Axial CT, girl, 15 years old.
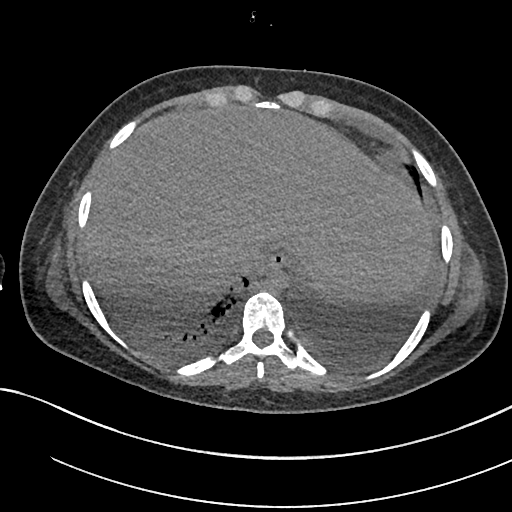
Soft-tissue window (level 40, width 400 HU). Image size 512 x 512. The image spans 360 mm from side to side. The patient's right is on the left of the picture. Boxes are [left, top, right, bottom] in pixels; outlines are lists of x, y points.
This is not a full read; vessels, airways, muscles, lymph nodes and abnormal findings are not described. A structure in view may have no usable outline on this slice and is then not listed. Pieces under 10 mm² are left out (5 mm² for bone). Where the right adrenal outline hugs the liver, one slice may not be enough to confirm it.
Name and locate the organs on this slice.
Spinal canal: [253, 329, 272, 348]. The esophagus is at [270, 251, 286, 268]. The liver is at outline 254,109 284,111 320,122 337,131 376,165 407,184 419,198 427,220 430,248 425,273 420,282 416,248 407,240 391,241 371,249 333,250 300,259 287,242 271,239 249,256 239,277 205,310 178,323 169,332 161,344 160,365 154,366 135,354 109,320 85,268 83,237 98,180 115,152 135,131 153,120 191,111. Spleen: outline 400,242 411,245 414,250 417,289 412,299 398,305 370,311 343,309 312,292 298,275 301,262 310,258 342,251 370,251. Bones at [78, 193, 91, 226]; outline 84,282 86,282 91,288 95,300 103,314 108,327 123,342 124,345 116,340 99,323 90,310 83,293; outline 132,122 134,123 134,126 130,134 123,141 111,147 110,144 116,134 123,127; outline 205,358 209,358 214,363 210,367 198,373 184,375 178,371 184,366 195,363; [206, 93, 225, 105]; outline 264,292 273,297 281,306 284,326 280,337 285,346 289,349 295,348 295,351 298,351 297,345 288,335 288,332 291,331 293,338 324,368 324,373 316,374 298,365 293,368 288,367 275,354 248,352 230,363 220,358 222,354 236,346 244,336 243,317 248,300 with a hole 264,318 274,335 274,341 260,349 251,340 251,335 262,325; [238, 86, 251, 99]; [256, 102, 278, 108]; [257, 362, 263, 377]; [279, 92, 304, 105]; [312, 102, 328, 114]; outline 425,312 428,312 429,314 428,322 423,334 413,349 398,364 391,369 377,376 369,377 372,374 382,370 394,359; outline 412,150 415,150 431,168 435,178 434,185 431,184 422,173; [441, 226, 452, 261]. Skin surface: [1, 263, 3, 274]; outline 192,66 257,66 336,74 376,86 406,102 426,118 451,145 469,173 493,223 509,270 510,289 491,342 464,367 406,395 352,409 290,415 218,409 169,399 89,367 47,345 32,330 26,318 18,282 20,248 36,201 78,137 109,104 149,78.